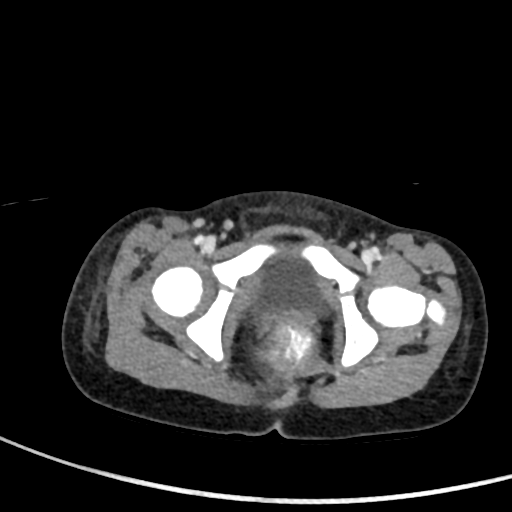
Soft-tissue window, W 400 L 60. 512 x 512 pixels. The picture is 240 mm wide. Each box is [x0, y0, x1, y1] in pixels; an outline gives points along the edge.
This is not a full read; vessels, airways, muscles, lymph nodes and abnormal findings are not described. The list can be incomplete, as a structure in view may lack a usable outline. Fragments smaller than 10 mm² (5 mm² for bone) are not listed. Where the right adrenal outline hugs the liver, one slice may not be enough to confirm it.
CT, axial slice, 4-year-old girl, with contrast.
Outlined structures:
Right femoral head: outline 178,267 192,269 196,272 201,281 201,293 197,303 189,312 183,315 174,315 165,311 156,301 153,294 153,287 157,279 166,271. The urinary bladder is at outline 281,250 295,251 311,265 321,283 323,303 320,308 311,312 272,314 253,319 250,316 250,309 260,268 269,256. The rectum is at outline 285,320 302,324 314,334 318,342 318,355 315,362 301,373 289,379 280,379 264,369 254,359 252,353 257,343 276,324. The uterus and cervix are at [275, 314, 314, 325]. Left proximal femur at outline 390,286 401,288 423,297 424,310 418,321 404,325 386,325 372,316 368,309 368,299 371,292 378,288; [427, 300, 444, 324]. Other bones: outline 221,289 232,292 233,295 227,307 221,327 220,340 223,356 217,361 208,355 187,334 186,329 191,323 207,312; outline 256,245 270,246 274,249 274,251 262,262 255,271 248,275 240,277 237,280 234,289 220,282 215,275 212,267 216,264 220,264 222,262 230,260; outline 309,246 319,246 326,249 339,263 357,276 358,280 353,288 349,291 341,293 340,286 335,279 327,278 319,274 311,262 302,254 304,249; outline 346,295 353,296 355,306 361,314 362,319 375,331 378,339 373,348 367,354 349,366 344,366 341,362 346,341 346,330 340,298. The outer skin contour is at outline 258,190 288,190 329,198 399,225 438,234 466,254 483,288 488,338 475,389 455,416 419,431 329,444 305,444 274,436 213,435 162,425 104,407 80,391 64,362 62,322 76,275 101,235 122,217 142,208 192,208 225,196.